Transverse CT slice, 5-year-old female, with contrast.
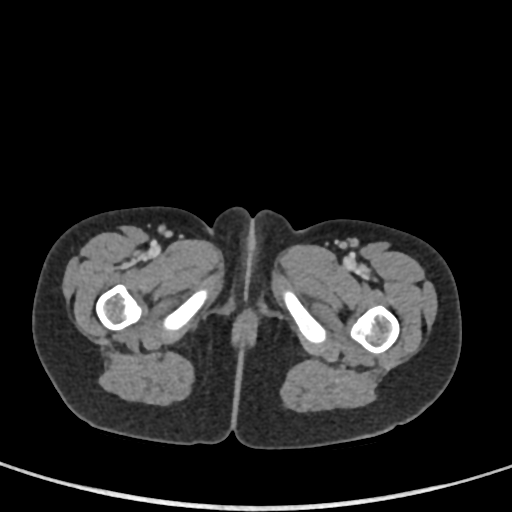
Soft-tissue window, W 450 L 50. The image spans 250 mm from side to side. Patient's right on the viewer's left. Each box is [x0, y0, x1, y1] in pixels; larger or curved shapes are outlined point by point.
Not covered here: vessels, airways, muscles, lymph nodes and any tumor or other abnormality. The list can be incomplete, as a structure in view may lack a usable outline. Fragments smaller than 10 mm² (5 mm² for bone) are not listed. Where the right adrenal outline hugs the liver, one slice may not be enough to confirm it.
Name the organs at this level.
Right proximal femur and left proximal femur.
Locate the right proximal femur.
At [96, 285, 140, 329].
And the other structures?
- Left proximal femur: [351, 307, 398, 352]
- Other bones: outline 200,291 203,291 205,293 205,298 193,315 180,327 176,329 167,328 164,323 167,317 194,294; outline 288,292 295,296 305,310 323,329 325,336 321,341 311,341 302,333 286,304 285,295
- Outer skin contour: outline 147,206 184,210 209,227 221,213 244,209 252,218 260,211 279,214 297,231 330,220 361,220 395,228 421,239 445,261 459,298 461,347 448,384 423,412 398,427 366,439 319,448 254,448 242,444 233,431 212,444 180,444 120,434 85,423 60,397 36,351 32,308 38,279 52,246 70,227 103,212